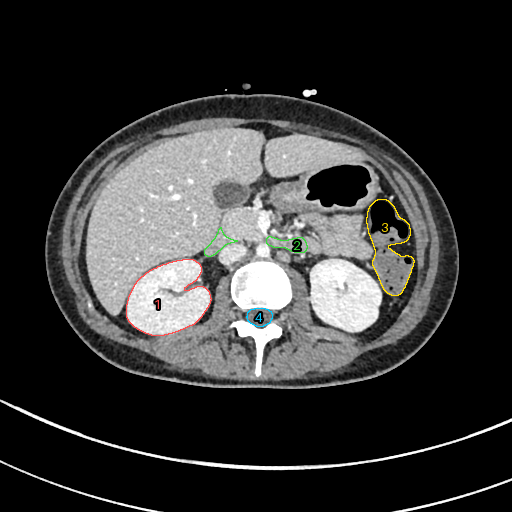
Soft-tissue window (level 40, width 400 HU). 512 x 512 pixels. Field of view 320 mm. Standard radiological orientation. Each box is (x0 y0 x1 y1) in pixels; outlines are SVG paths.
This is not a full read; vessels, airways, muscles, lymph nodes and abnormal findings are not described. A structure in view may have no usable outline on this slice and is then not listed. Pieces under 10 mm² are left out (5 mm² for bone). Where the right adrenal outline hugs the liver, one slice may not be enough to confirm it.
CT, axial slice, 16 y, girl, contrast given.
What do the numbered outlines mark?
1: right kidney
2: duodenum
3: large intestine
4: spinal canal
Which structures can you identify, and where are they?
Spinal canal: (246 308 272 326)
Liver: outline M216 128L250 129L263 135L258 156L261 174L251 183L227 177L216 180L209 189V196L220 218L211 239L191 255L166 259L145 270L129 288L119 312L110 314L92 287L86 262L88 223L100 193L113 176L148 150L178 136Z; outline M297 133L347 146L360 152L365 159L335 161L311 167L292 175L272 176L264 165L266 143L273 138Z
Gallbladder: (211 180 250 211)
Stomach: outline M342 162H362L370 166L375 173L377 179L375 197L363 208L280 211L273 205L270 191L275 184L296 181L304 172Z
Pancreas: (221 207 262 241)
Duodenum: outline M220 227L227 237L237 241L228 243L215 254L207 256L204 254V249L215 237Z; (266 236 307 252)
Small intestine: outline M303 212H317L321 214H353L360 212L363 214V221L359 235L372 247L373 252L371 256L366 260H362L342 255L330 256L309 253L307 251L308 242L305 236H309L317 241L320 237L309 223L296 218L299 213Z
Large intestine: outline M377 199L388 200L394 206L398 215L409 224L410 228V235L406 241L388 246L401 256L408 255L414 260L405 287L398 295H391L383 289L372 265L375 250L368 233L366 217L369 206Z
Right kidney: outline M182 259H193L201 266L197 279L184 289L203 286L209 291L211 300L202 316L194 324L164 335H151L134 327L126 317V304L136 281L157 266Z
Left kidney: outline M329 258H338L355 264L371 276L381 291L377 318L360 331H346L326 323L314 311L310 300V270L318 262Z
Bones: (231 261 291 309); outline M240 320L249 322L260 329L264 328L270 323H274L279 326L282 330L279 337L272 338L265 343L261 358V371L260 374L257 376L255 373V340L250 335L243 337L240 336L238 334L237 329L234 326H231L233 322Z
Skin surface: outline M214 95L293 97L344 112L394 142L433 183L453 224L459 271L453 297L441 322L402 363L375 377L326 387H203L145 377L121 369L95 353L66 320L52 294L44 257L48 223L62 189L84 159L121 128L167 106Z